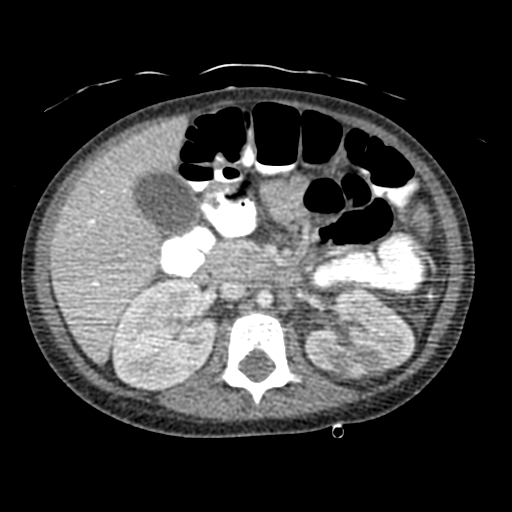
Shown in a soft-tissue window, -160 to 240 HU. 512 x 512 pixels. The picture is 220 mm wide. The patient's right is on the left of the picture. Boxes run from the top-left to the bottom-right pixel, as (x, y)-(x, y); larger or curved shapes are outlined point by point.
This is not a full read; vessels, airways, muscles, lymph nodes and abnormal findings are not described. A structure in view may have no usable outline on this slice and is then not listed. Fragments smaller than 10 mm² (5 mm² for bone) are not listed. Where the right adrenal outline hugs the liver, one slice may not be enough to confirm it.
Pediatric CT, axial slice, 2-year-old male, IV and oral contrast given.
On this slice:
Spinal canal at (241, 350)-(273, 382). Liver at outline (181, 113) (185, 114) (186, 120) (173, 169) (145, 170) (129, 190) (134, 207) (159, 232) (157, 266) (151, 280) (128, 302) (119, 316) (109, 358) (99, 365) (73, 336) (52, 288) (49, 258) (54, 228) (70, 190) (94, 160) (144, 128). Gallbladder: outline (154, 170) (164, 170) (175, 174) (193, 195) (198, 207) (198, 217) (189, 229) (173, 231) (162, 227) (149, 220) (134, 203) (131, 192) (135, 182) (144, 173). The spleen is at (412, 200)-(432, 241). Pancreas: (227, 240)-(264, 275). The duodenum is at (192, 269)-(303, 286). The small intestine is at outline (347, 168) (361, 174) (373, 193) (388, 199) (395, 215) (395, 226) (373, 248) (330, 254) (305, 271) (301, 261) (311, 248) (314, 219) (307, 217) (291, 224) (274, 222) (260, 199) (260, 182) (288, 177) (296, 170) (310, 175) (337, 177). Large intestine: outline (256, 102) (293, 103) (332, 114) (369, 130) (410, 160) (419, 179) (419, 197) (410, 210) (410, 220) (426, 267) (425, 282) (418, 293) (390, 294) (355, 284) (318, 290) (312, 284) (312, 272) (321, 262) (337, 255) (373, 250) (400, 225) (388, 197) (374, 191) (358, 169) (345, 165) (328, 165) (317, 170) (299, 163) (290, 172) (273, 176) (258, 175) (252, 167) (247, 167) (246, 174) (258, 209) (257, 228) (246, 235) (218, 239) (190, 277) (173, 277) (161, 270) (158, 261) (163, 238) (172, 233) (189, 232) (201, 215) (195, 194) (176, 171) (190, 118) (209, 108). Right kidney at outline (173, 279) (184, 279) (199, 287) (200, 298) (193, 320) (201, 323) (214, 319) (215, 338) (206, 360) (192, 375) (164, 389) (140, 389) (121, 380) (114, 370) (116, 329) (124, 311) (140, 292). The left kidney is at outline (353, 289) (365, 290) (386, 304) (409, 325) (414, 336) (413, 351) (404, 362) (362, 379) (341, 378) (320, 369) (308, 358) (305, 347) (306, 338) (313, 330) (332, 331) (340, 345) (351, 343) (351, 331) (365, 330) (350, 316) (344, 305) (335, 300) (340, 294). Skeleton at outline (252, 313) (267, 315) (278, 322) (282, 329) (288, 370) (298, 380) (291, 379) (281, 386) (267, 388) (257, 402) (248, 389) (232, 386) (223, 378) (228, 366) (231, 329) (239, 318) with a hole (255, 346) (263, 349) (276, 365) (276, 368) (259, 383) (250, 381) (237, 368) (238, 362). The outer skin contour is at outline (231, 87) (309, 92) (344, 99) (373, 110) (404, 130) (433, 157) (461, 201) (474, 256) (473, 290) (463, 328) (451, 355) (434, 378) (416, 395) (388, 413) (341, 427) (292, 434) (193, 438) (157, 433) (122, 422) (84, 401) (55, 373) (34, 338) (22, 295) (22, 251) (32, 212) (55, 174) (92, 137) (134, 111) (181, 96).